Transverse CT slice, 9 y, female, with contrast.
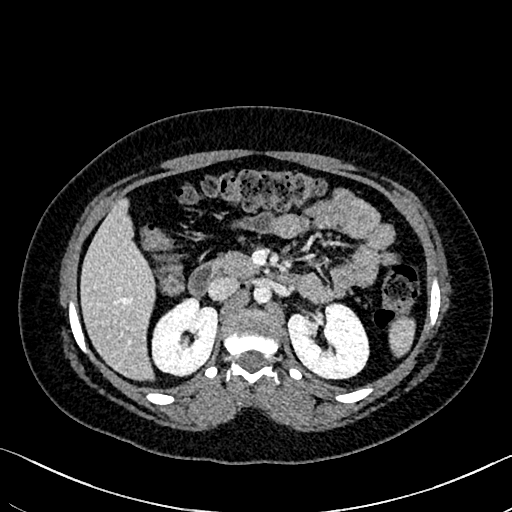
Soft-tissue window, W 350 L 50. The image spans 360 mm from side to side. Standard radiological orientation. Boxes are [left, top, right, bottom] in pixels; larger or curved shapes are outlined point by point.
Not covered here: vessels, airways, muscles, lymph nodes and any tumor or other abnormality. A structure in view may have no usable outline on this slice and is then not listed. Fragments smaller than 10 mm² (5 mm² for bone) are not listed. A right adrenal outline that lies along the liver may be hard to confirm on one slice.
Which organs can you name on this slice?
Vertebral canal, liver, spleen, pancreas, duodenum, small bowel, large bowel, right kidney and left kidney.
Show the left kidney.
Outline 334,303 347,307 355,314 368,343 365,364 357,373 345,378 326,378 310,370 297,356 288,332 289,318 294,314 303,316 306,319 308,337 320,348 320,355 334,356 335,348 324,333 327,322 325,309; area 19.1 cm².
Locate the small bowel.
Outline 335,187 353,192 378,212 382,222 394,226 395,238 386,248 399,254 401,261 381,265 375,280 368,285 352,286 340,299 315,304 298,291 300,280 313,273 328,290 333,291 332,269 347,261 366,241 364,238 356,239 330,227 308,228 294,237 284,238 252,229 232,229 232,223 262,213 272,213 276,217 301,214 315,202 329,199; area 35.3 cm².
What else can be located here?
- Vertebral canal: [238, 350, 265, 373]
- Liver: outline 126,198 129,199 126,211 133,227 132,240 147,262 155,283 155,298 145,334 154,380 128,378 106,363 90,339 82,312 82,263 108,213; area 46.4 cm²
- Spleen: [388, 317, 415, 357]; area 4.2 cm²
- Pancreas: [215, 251, 259, 280]; area 4.2 cm²
- Duodenum: [188, 262, 225, 296]; [266, 272, 299, 285]; area 5.5 cm²
- Large bowel: [139, 223, 185, 296]; outline 243,168 295,171 307,176 321,177 326,182 327,192 324,198 314,198 305,207 288,212 248,213 230,201 210,198 195,205 184,205 175,198 176,189 186,180 195,183 202,174 214,176; [372, 263, 420, 330]; area 44.8 cm²
- Right kidney: outline 188,298 196,299 200,308 213,308 217,313 217,324 211,351 206,361 194,372 179,376 162,371 155,365 152,357 153,332 156,324 165,314; area 19.1 cm²
- Bone: outline 71,303 73,304 81,328 85,350 80,347 72,331 70,324; [147, 393, 173, 404]; [205, 367, 216, 378]; [225, 334, 277, 357]; outline 233,363 238,365 250,374 257,372 263,367 271,367 271,371 275,373 277,381 272,375 268,376 262,374 255,381 249,382 242,375 233,374 231,368; [290, 369, 301, 379]; outline 368,388 371,389 371,391 368,394 361,399 353,402 343,402 336,398 337,396 342,394 348,394 351,392; [430, 281, 439, 323]
- Body surface (skin): outline 228,106 311,110 346,118 376,130 416,156 446,186 473,226 491,277 493,311 487,344 475,371 462,389 441,409 407,431 367,449 311,463 230,465 179,459 146,451 79,423 49,398 34,376 20,335 18,294 32,236 49,204 89,162 134,130 176,114